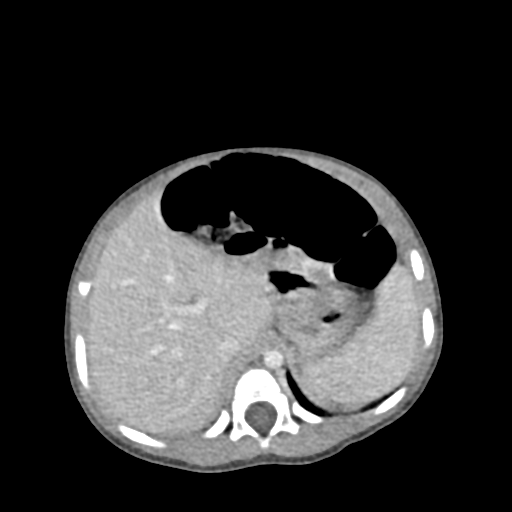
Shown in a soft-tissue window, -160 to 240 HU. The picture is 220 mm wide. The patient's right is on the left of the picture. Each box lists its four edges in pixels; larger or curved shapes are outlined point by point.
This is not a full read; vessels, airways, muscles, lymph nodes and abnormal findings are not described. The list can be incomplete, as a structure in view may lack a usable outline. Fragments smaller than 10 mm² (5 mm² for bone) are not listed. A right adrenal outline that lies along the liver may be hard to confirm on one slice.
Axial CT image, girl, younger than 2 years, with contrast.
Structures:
[{"structure": "liver", "location": ["outline (158, 186) (154, 215) (159, 226) (168, 234) (199, 246) (248, 273) (269, 300) (274, 318) (253, 342) (234, 357) (225, 375) (218, 407) (210, 420) (194, 433) (175, 437) (130, 427) (109, 414) (96, 393) (88, 356) (89, 300) (104, 246) (122, 219)"]},
{"structure": "large intestine", "location": ["outline (242, 150) (278, 153) (321, 168) (361, 192) (380, 214) (397, 244) (398, 259) (377, 285) (371, 309) (365, 317) (360, 297) (336, 280) (328, 264) (309, 259) (281, 237) (267, 237) (251, 229) (237, 229) (213, 249) (172, 233) (162, 225) (156, 205) (160, 189) (168, 178) (200, 162)"]},
{"structure": "small intestine", "location": ["outline (238, 230) (250, 230) (266, 238) (280, 238) (284, 240) (308, 260) (327, 265) (331, 271) (333, 280) (309, 265) (286, 258) (266, 260) (257, 267) (253, 274) (250, 273) (216, 252) (226, 239)"]},
{"structure": "spinal canal", "location": ["outline (258, 401) (265, 401) (271, 403) (276, 413) (274, 423) (266, 430) (255, 429) (246, 421) (245, 418) (246, 408) (250, 404)"]},
{"structure": "stomach", "location": ["outline (273, 260) (305, 265) (349, 291) (359, 301) (360, 317) (354, 329) (332, 350) (313, 361) (299, 359) (293, 340) (278, 327) (272, 300) (258, 280) (258, 269)"]},
{"structure": "spleen", "location": ["outline (400, 265) (411, 279) (419, 315) (418, 346) (409, 372) (391, 391) (360, 407) (345, 407) (325, 401) (306, 386) (300, 376) (301, 370) (335, 351) (365, 322) (374, 308) (381, 284)"]},
{"structure": "bones", "location": ["left=75, top=335, right=87, bottom=387", "left=78, top=282, right=90, bottom=295", "left=119, top=425, right=163, bottom=446", "left=205, top=410, right=229, bottom=437", "outline (254, 369) (265, 370) (275, 380) (280, 392) (287, 399) (289, 417) (298, 426) (296, 433) (280, 430) (271, 435) (270, 432) (278, 415) (277, 410) (267, 400) (256, 400) (246, 407) (243, 418) (257, 436) (244, 434) (235, 440) (230, 438) (234, 428) (232, 403) (234, 401) (236, 386) (244, 374)", "left=292, top=402, right=320, bottom=423", "left=375, top=389, right=404, bottom=413", "left=410, top=250, right=423, bottom=279", "left=422, top=309, right=433, bottom=345"]},
{"structure": "skin surface", "location": ["outline (251, 147) (289, 148) (338, 160) (368, 174) (395, 197) (415, 225) (437, 279) (443, 316) (439, 356) (421, 394) (402, 415) (378, 431) (317, 461) (297, 465) (259, 465) (215, 473) (153, 463) (127, 453) (109, 441) (88, 418) (74, 392) (64, 351) (64, 310) (72, 269) (96, 221) (131, 186) (190, 158)"]}]